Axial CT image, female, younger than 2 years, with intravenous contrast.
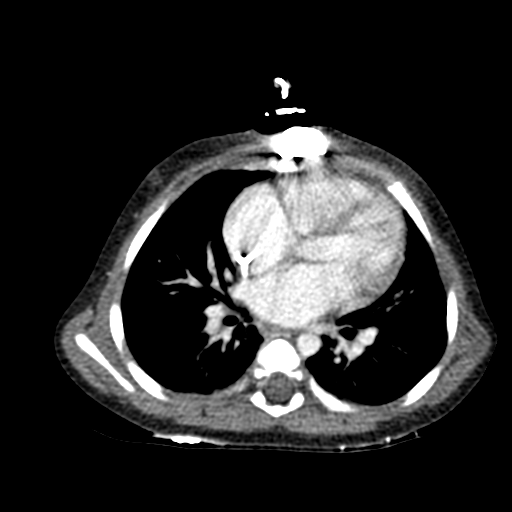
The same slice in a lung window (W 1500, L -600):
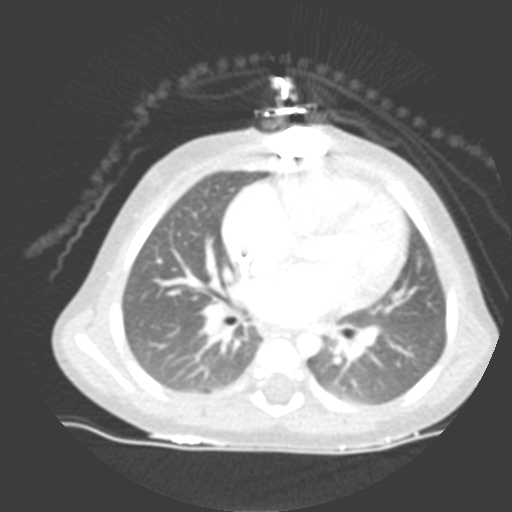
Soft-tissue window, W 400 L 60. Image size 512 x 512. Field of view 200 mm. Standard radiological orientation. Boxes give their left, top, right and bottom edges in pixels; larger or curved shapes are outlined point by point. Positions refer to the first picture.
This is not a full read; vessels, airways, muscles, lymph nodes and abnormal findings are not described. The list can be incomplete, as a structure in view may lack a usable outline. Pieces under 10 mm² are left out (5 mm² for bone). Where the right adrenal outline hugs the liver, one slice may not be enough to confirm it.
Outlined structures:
Vertebral canal: left=265, top=377, right=291, bottom=401
Right lung: outline (222, 169) (260, 170) (267, 174) (245, 187) (229, 205) (222, 223) (222, 237) (235, 272) (225, 286) (216, 279) (211, 283) (216, 292) (245, 310) (244, 322) (253, 326) (262, 340) (251, 363) (230, 384) (208, 393) (175, 391) (150, 376) (130, 351) (122, 319) (122, 292) (136, 255) (163, 214) (197, 180) with a hole (219, 301) (228, 308) (223, 322) (232, 330) (226, 338) (212, 340) (206, 330) (204, 312)
Left lung: outline (411, 225) (419, 231) (429, 249) (445, 298) (445, 345) (441, 355) (406, 391) (381, 403) (359, 399) (322, 385) (307, 364) (309, 358) (325, 350) (331, 355) (331, 362) (342, 365) (345, 371) (375, 343) (381, 331) (376, 324) (361, 327) (342, 320) (361, 310) (373, 314) (381, 307) (376, 304) (392, 286) (406, 261) with a hole (401, 289) (404, 291) (402, 301) (386, 313) (383, 308)
Heart: outline (312, 171) (350, 174) (383, 189) (395, 201) (403, 218) (403, 258) (386, 289) (364, 305) (316, 323) (278, 323) (260, 313) (245, 294) (226, 248) (224, 223) (231, 204) (247, 187) (276, 176)
Esophagus: left=259, top=322, right=287, bottom=336
Right nipple area: left=147, top=167, right=161, bottom=184
Bone: outline (78, 334) (83, 334) (96, 347) (109, 364) (132, 386) (132, 391) (127, 390) (103, 365) (78, 345) (75, 338); left=109, top=304, right=123, bottom=350; outline (156, 214) (157, 216) (153, 225) (137, 249) (135, 257) (133, 259) (133, 263) (131, 265) (131, 269) (129, 268) (126, 271) (124, 271) (121, 268) (134, 240) (142, 228); left=128, top=362, right=165, bottom=399; left=171, top=436, right=200, bottom=442; left=250, top=392, right=303, bottom=416; left=254, top=339, right=302, bottom=379; outline (312, 379) (315, 384) (325, 393) (332, 396) (340, 402) (346, 404) (351, 409) (348, 411) (330, 409) (314, 393) (310, 384) (310, 381); outline (396, 184) (399, 184) (407, 194) (422, 221) (425, 224) (427, 234) (420, 228) (408, 209) (390, 189); outline (438, 367) (438, 374) (425, 393) (415, 401) (405, 405) (404, 403) (409, 392) (426, 375); left=447, top=291, right=457, bottom=341
Body surface (skin): outline (304, 122) (332, 126) (387, 150) (410, 165) (431, 187) (461, 240) (496, 330) (495, 346) (487, 365) (473, 389) (453, 410) (424, 428) (416, 438) (383, 449) (341, 454) (218, 450) (204, 442) (179, 445) (153, 438) (152, 434) (97, 403) (69, 378) (54, 351) (55, 326) (87, 279) (122, 208) (154, 165) (174, 150) (199, 138) (243, 130) (280, 132)